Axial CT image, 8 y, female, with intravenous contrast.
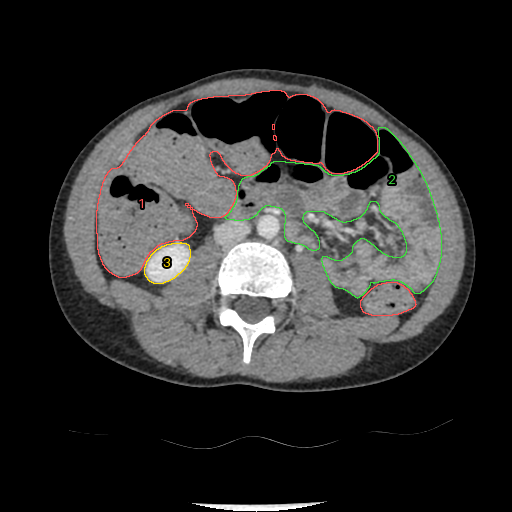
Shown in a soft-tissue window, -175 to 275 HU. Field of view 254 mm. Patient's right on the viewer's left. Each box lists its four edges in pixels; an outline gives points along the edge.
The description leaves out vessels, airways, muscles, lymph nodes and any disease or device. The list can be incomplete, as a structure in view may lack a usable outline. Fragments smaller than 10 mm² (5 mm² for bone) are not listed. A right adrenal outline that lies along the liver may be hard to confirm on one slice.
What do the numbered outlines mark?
1: large intestine
2: small intestine
3: right kidney
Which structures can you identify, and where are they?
Large intestine: outline (269, 90) (284, 91) (289, 97) (307, 94) (317, 98) (328, 112) (340, 110) (363, 119) (376, 132) (377, 152) (356, 169) (331, 173) (320, 162) (287, 159) (277, 148) (262, 169) (251, 175) (240, 175) (213, 151) (209, 155) (215, 171) (231, 179) (235, 185) (235, 199) (228, 212) (221, 217) (209, 217) (193, 209) (197, 226) (189, 237) (158, 245) (135, 274) (118, 277) (109, 272) (98, 254) (96, 233) (97, 203) (107, 172) (122, 163) (150, 125) (162, 115) (172, 110) (185, 110) (190, 102) (201, 98); left=360, top=282, right=416, bottom=315; 66.3 cm²
Liver: outline (132, 139) (134, 141) (132, 146) (121, 162) (115, 166) (114, 163) (119, 153) (124, 146)
Right kidney: left=144, top=242, right=190, bottom=283; 3.5 cm²
Small intestine: outline (378, 127) (387, 128) (405, 147) (427, 184) (437, 213) (441, 233) (440, 262) (433, 281) (420, 293) (414, 293) (402, 282) (392, 279) (371, 282) (357, 298) (335, 287) (326, 275) (322, 256) (341, 260) (360, 238) (389, 256) (400, 257) (405, 253) (402, 232) (380, 212) (375, 201) (369, 203) (360, 217) (346, 222) (323, 211) (307, 211) (302, 218) (318, 237) (319, 248) (316, 250) (285, 239) (285, 215) (278, 207) (266, 205) (249, 219) (224, 217) (236, 201) (241, 179) (257, 174) (273, 161) (318, 165) (332, 175) (360, 169) (379, 152); 41.0 cm²
Bones: outline (246, 242) (265, 244) (276, 249) (283, 256) (292, 287) (285, 296) (274, 298) (247, 293) (222, 294) (217, 278) (223, 260) (232, 248); outline (223, 308) (233, 310) (243, 321) (249, 324) (255, 324) (268, 316) (271, 316) (274, 320) (274, 331) (272, 333) (263, 332) (254, 340) (251, 348) (250, 359) (247, 363) (243, 360) (244, 346) (241, 335) (233, 326) (222, 325) (220, 322) (220, 313)
Skin surface: outline (239, 69) (293, 72) (343, 84) (378, 104) (425, 141) (453, 176) (466, 202) (473, 227) (473, 278) (463, 310) (452, 330) (438, 348) (415, 367) (378, 383) (327, 391) (291, 392) (248, 385) (189, 386) (158, 379) (113, 361) (85, 342) (66, 319) (52, 284) (49, 237) (58, 194) (79, 153) (104, 126) (132, 106) (208, 76)